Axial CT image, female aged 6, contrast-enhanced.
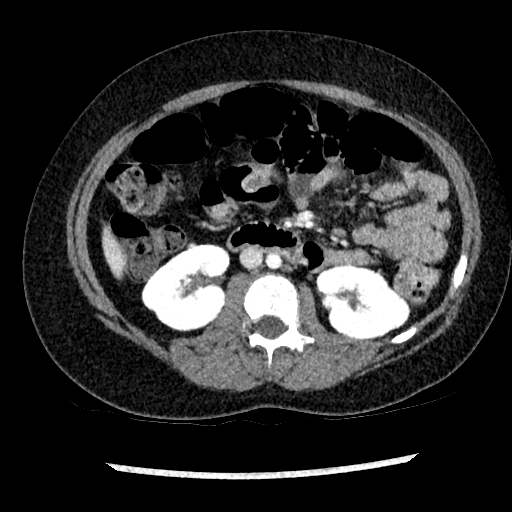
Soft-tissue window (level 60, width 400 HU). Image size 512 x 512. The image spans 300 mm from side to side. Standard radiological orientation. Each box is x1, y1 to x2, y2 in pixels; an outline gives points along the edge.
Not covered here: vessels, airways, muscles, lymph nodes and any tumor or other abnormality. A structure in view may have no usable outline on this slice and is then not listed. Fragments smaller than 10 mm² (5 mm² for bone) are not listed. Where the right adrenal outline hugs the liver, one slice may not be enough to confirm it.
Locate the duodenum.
Outline [256, 219, 271, 220, 293, 230, 297, 234, 300, 239, 300, 246, 295, 262, 291, 263, 287, 261, 275, 250, 263, 251, 257, 247, 248, 246, 237, 252, 232, 252, 227, 248, 226, 241, 231, 232, 239, 225].
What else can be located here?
Liver: outline [107, 227, 109, 228, 111, 235, 121, 247, 124, 255, 123, 270, 119, 278, 113, 272, 103, 250, 103, 235]
Large intestine: outline [251, 84, 278, 88, 286, 92, 293, 103, 291, 115, 277, 137, 283, 173, 280, 198, 268, 209, 246, 205, 225, 220, 206, 214, 197, 197, 199, 183, 222, 167, 242, 161, 251, 145, 245, 139, 228, 147, 210, 143, 201, 160, 179, 167, 183, 177, 183, 199, 162, 216, 142, 216, 151, 226, 169, 223, 180, 226, 188, 236, 187, 244, 160, 264, 142, 283, 131, 283, 125, 270, 122, 245, 110, 230, 110, 218, 118, 211, 119, 202, 104, 184, 106, 169, 126, 159, 130, 140, 162, 116, 174, 110, 199, 112, 218, 96]; outline [403, 259, 423, 260, 439, 264, 441, 268, 440, 280, 429, 293, 426, 300, 420, 305, 414, 304, 403, 297, 393, 286, 394, 266, 396, 262]
Right kidney: outline [201, 244, 212, 244, 224, 249, 228, 255, 227, 265, 217, 276, 185, 276, 180, 282, 179, 292, 187, 296, 202, 286, 215, 284, 223, 290, 224, 302, 220, 311, 204, 325, 189, 330, 174, 329, 144, 304, 142, 292, 150, 277, 159, 268, 181, 252]
Spinal canal: outline [267, 314, 280, 317, 287, 325, 287, 328, 274, 339, 269, 339, 263, 336, 254, 328, 256, 320, 260, 316]
Small intestine: outline [318, 98, 337, 102, 352, 113, 380, 112, 407, 126, 422, 139, 427, 148, 424, 167, 450, 183, 446, 204, 451, 211, 451, 224, 446, 234, 448, 247, 440, 260, 413, 256, 391, 258, 372, 247, 357, 244, 352, 238, 351, 233, 361, 225, 371, 221, 383, 226, 384, 216, 389, 211, 413, 204, 423, 195, 414, 190, 396, 201, 373, 200, 370, 193, 374, 189, 400, 175, 388, 162, 369, 177, 342, 179, 325, 185, 309, 197, 308, 206, 303, 210, 290, 201, 280, 135, 300, 102, 314, 107]; outline [310, 239, 331, 248, 358, 248, 373, 257, 375, 263, 373, 265, 347, 263, 333, 264, 325, 267, 317, 273, 309, 274, 307, 271, 307, 262, 300, 255, 300, 251, 302, 245]
Left kidney: outline [341, 266, 365, 268, 381, 275, 407, 303, 409, 312, 406, 319, 386, 333, 369, 338, 351, 337, 335, 329, 328, 318, 328, 310, 322, 301, 317, 279, 321, 272]
Skeleton: outline [267, 275, 280, 276, 293, 286, 298, 302, 298, 325, 296, 328, 301, 335, 313, 338, 312, 342, 305, 342, 300, 351, 297, 348, 292, 349, 284, 345, 276, 347, 272, 352, 270, 363, 268, 362, 266, 349, 258, 344, 252, 346, 249, 337, 257, 333, 264, 338, 275, 339, 283, 334, 288, 326, 273, 314, 264, 314, 252, 319, 244, 307, 244, 298, 250, 286, 257, 279]; x1=392 y1=327 x2=415 y2=342; x1=453 y1=256 x2=466 y2=287
Outer skin contour: outline [241, 30, 326, 34, 361, 42, 397, 56, 427, 75, 456, 103, 489, 153, 510, 214, 510, 282, 487, 330, 465, 360, 443, 380, 405, 401, 356, 417, 314, 415, 274, 408, 195, 421, 141, 417, 101, 402, 76, 384, 51, 358, 36, 332, 23, 286, 24, 233, 38, 184, 71, 126, 109, 83, 138, 62, 190, 40]